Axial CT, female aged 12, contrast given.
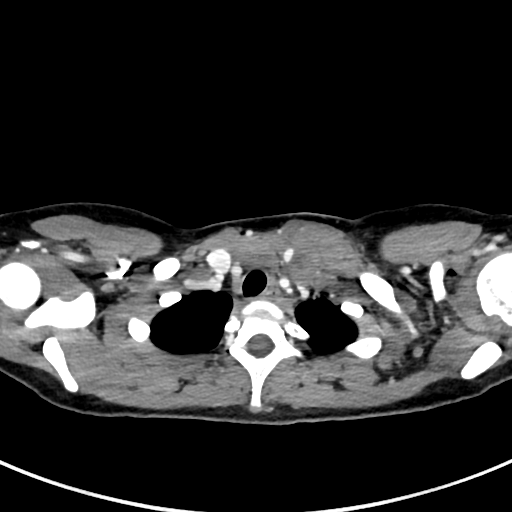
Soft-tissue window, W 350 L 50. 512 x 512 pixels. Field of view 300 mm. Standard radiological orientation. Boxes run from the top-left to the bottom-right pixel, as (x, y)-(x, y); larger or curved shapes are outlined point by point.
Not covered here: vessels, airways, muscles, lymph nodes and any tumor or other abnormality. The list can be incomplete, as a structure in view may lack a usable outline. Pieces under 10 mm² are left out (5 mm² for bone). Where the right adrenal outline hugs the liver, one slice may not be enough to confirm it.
Anatomy:
The right lung is at outline (198, 291) (223, 292) (231, 299) (231, 309) (217, 344) (205, 351) (185, 353) (169, 351) (155, 344) (151, 337) (151, 325) (154, 318) (185, 296). The thymus is at outline (247, 241) (262, 241) (270, 245) (277, 255) (277, 263) (270, 267) (250, 266) (240, 263) (234, 257) (233, 252) (239, 244). Vertebral canal at outline (259, 335) (269, 338) (273, 345) (270, 351) (261, 356) (254, 355) (247, 349) (247, 345) (250, 340) (255, 336). Esophagus: (264, 286)-(281, 301). The left lung is at outline (321, 298) (335, 306) (352, 322) (356, 329) (356, 334) (352, 341) (338, 349) (328, 352) (319, 352) (313, 348) (309, 342) (310, 335) (298, 322) (296, 317) (296, 309) (300, 304). The bone is at outline (15, 262) (29, 267) (39, 280) (39, 293) (36, 299) (25, 308) (11, 307) (1, 298) (1, 268); outline (84, 292) (89, 292) (91, 294) (95, 309) (93, 318) (83, 327) (59, 328) (52, 325) (40, 325) (29, 328) (26, 326) (25, 321) (28, 317) (51, 297) (56, 297) (64, 302) (70, 302); outline (50, 337) (56, 338) (63, 352) (68, 371) (77, 384) (77, 389) (75, 391) (68, 389) (64, 385) (57, 370) (48, 361) (43, 353) (44, 342); outline (132, 318) (137, 318) (145, 322) (149, 328) (147, 337) (141, 342) (135, 340) (129, 332) (128, 325); outline (168, 258) (175, 258) (178, 261) (178, 269) (166, 279) (156, 279) (154, 274) (155, 266) (162, 260); (159, 291)-(181, 306); outline (255, 301) (269, 302) (281, 311) (282, 316) (277, 321) (278, 325) (283, 330) (285, 339) (300, 354) (282, 358) (267, 374) (261, 385) (260, 404) (258, 406) (252, 405) (251, 402) (252, 381) (249, 372) (229, 350) (228, 339) (231, 335) (233, 340) (238, 335) (238, 331) (236, 329) (230, 332) (225, 329) (232, 316) (238, 320) (241, 327) (244, 322) (243, 310) with a hole (259, 332) (266, 333) (274, 342) (275, 348) (264, 358) (256, 359) (242, 347) (251, 336); (285, 322)-(307, 338); (341, 301)-(363, 317); outline (366, 337) (376, 337) (380, 340) (380, 347) (372, 356) (368, 358) (362, 358) (347, 348) (349, 345); outline (363, 273) (374, 274) (390, 285) (394, 299) (400, 310) (398, 312) (381, 304) (366, 291) (360, 279) (360, 276); outline (435, 262) (441, 263) (443, 271) (442, 284) (444, 295) (437, 300) (435, 299) (430, 279) (430, 270); outline (486, 342) (493, 342) (497, 345) (501, 351) (501, 354) (490, 366) (483, 371) (470, 378) (463, 377) (461, 371) (474, 352); outline (506, 253) (510, 253) (511, 258) (510, 325) (498, 314) (488, 315) (485, 313) (481, 306) (477, 290) (478, 276) (483, 268) (494, 258). The body surface (skin) is at outline (65, 202) (116, 204) (184, 227) (292, 212) (355, 217) (422, 203) (510, 214) (510, 381) (475, 397) (424, 411) (287, 425) (101, 417) (58, 407) (0, 371) (0, 216) (5, 212).